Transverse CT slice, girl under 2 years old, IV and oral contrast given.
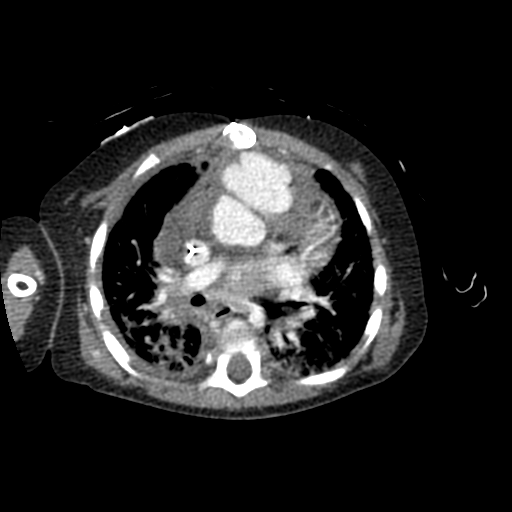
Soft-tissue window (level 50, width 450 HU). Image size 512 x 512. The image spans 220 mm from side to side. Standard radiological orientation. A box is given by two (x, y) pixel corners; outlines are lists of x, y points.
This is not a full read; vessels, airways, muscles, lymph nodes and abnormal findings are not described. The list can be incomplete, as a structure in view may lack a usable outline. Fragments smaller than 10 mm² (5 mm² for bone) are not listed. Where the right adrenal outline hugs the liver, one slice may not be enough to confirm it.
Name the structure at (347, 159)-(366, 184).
Left nipple region.
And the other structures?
- Spinal canal: (227, 355)-(251, 379)
- Right lung: outline (183, 160) (205, 163) (207, 173) (171, 215) (155, 241) (153, 254) (157, 288) (153, 305) (163, 322) (195, 326) (202, 342) (192, 363) (180, 369) (170, 369) (141, 359) (122, 339) (104, 299) (100, 266) (110, 227) (130, 195) (158, 169)
- Left lung: outline (325, 176) (332, 176) (340, 183) (357, 210) (371, 248) (373, 283) (368, 317) (359, 340) (340, 360) (318, 366) (308, 359) (301, 334) (305, 324) (326, 304) (317, 294) (313, 280) (331, 259) (341, 239) (342, 224) (334, 201) (321, 187) (320, 180)
- Esophagus: (205, 301)-(239, 323)
- Bones: (7, 273)-(36, 296); (90, 223)-(106, 270); (90, 284)-(103, 318); outline (106, 330) (118, 341) (124, 349) (129, 357) (127, 363) (130, 368) (136, 373) (136, 375) (125, 369) (116, 360) (108, 349) (103, 338) (103, 332); (136, 154)-(159, 175); outline (240, 339) (253, 340) (255, 349) (259, 352) (260, 356) (259, 374) (260, 377) (266, 381) (266, 384) (254, 388) (242, 396) (237, 396) (222, 387) (215, 387) (211, 385) (204, 386) (203, 384) (215, 372) (218, 357) (226, 350) (226, 345) (228, 343) (231, 344) (237, 342) with a hole (236, 351) (241, 351) (246, 355) (252, 368) (251, 376) (244, 383) (238, 385) (229, 380) (226, 375) (228, 360) (231, 354); (226, 127)-(250, 147); (300, 368)-(345, 384); (355, 198)-(370, 230); (365, 308)-(381, 345); (374, 265)-(386, 294)
- Skin surface: outline (174, 112) (208, 112) (234, 117) (270, 114) (314, 117) (352, 134) (384, 164) (399, 188) (411, 220) (421, 262) (426, 305) (426, 325) (421, 341) (393, 374) (365, 389) (296, 413) (261, 419) (216, 419) (176, 413) (114, 397) (65, 379) (22, 355) (1, 306) (1, 223) (33, 211) (56, 182) (115, 131) (149, 116)